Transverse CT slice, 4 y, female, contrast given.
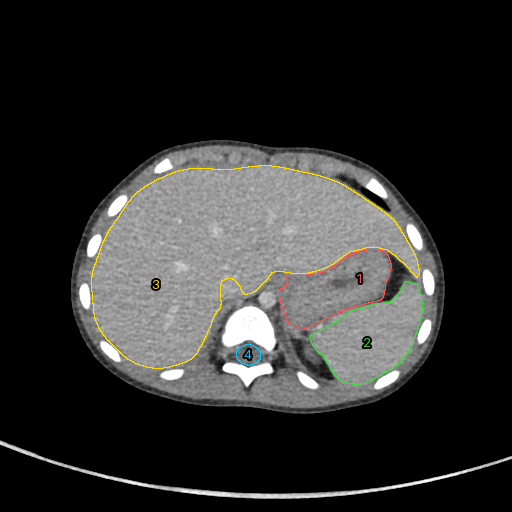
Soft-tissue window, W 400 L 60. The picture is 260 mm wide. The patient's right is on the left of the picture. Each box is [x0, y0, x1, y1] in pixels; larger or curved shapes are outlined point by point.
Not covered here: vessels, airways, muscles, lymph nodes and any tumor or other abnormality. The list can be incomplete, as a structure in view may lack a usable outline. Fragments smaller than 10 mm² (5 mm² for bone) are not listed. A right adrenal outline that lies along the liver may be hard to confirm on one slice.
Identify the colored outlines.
1: stomach
2: spleen
3: liver
4: spinal canal
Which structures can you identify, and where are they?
- Liver: outline 258,165 279,166 332,179 380,208 393,218 413,250 419,269 417,277 386,249 366,247 350,251 333,264 316,271 272,272 255,291 247,294 233,279 227,278 220,285 220,308 191,359 163,368 146,367 127,359 98,328 92,303 92,270 114,221 137,191 172,172 188,168 233,169
- Spinal canal: outline 245,344 251,344 259,350 260,359 256,363 247,365 241,363 237,359 236,351 239,347
- Esophagus: [271, 273, 285, 285]
- Stomach: outline 367,249 385,251 391,263 380,300 343,310 304,329 287,322 279,297 279,290 287,281 287,274 321,272 346,256
- Left adrenal gland: [292, 326, 308, 341]
- Left kidney: [304, 344, 320, 363]
- Spleen: outline 404,281 415,283 422,299 422,313 410,349 398,364 370,381 352,384 339,380 312,345 310,335 351,310 389,302
- Skeleton: [79, 284, 90, 308]; [87, 234, 101, 256]; [100, 341, 120, 361]; [108, 195, 127, 216]; [154, 159, 172, 172]; [161, 369, 183, 379]; outline 246,306 253,306 261,310 271,324 275,342 270,350 267,350 251,339 245,339 231,346 227,346 223,342 222,337 226,330 228,320 236,311; outline 227,363 240,364 248,368 268,363 272,370 269,373 264,373 256,376 246,385 237,374 227,372 223,369 223,366; [298, 372, 317, 388]; [366, 179, 386, 197]; [374, 370, 398, 388]; [406, 224, 422, 249]; [417, 320, 431, 343]; [422, 270, 434, 294]
- Outer skin contour: outline 205,140 319,148 345,154 379,172 410,204 428,229 439,253 444,295 441,322 433,347 419,369 402,386 370,403 318,413 198,405 139,389 113,374 92,354 76,324 71,299 74,257 90,216 125,176 154,154 180,144